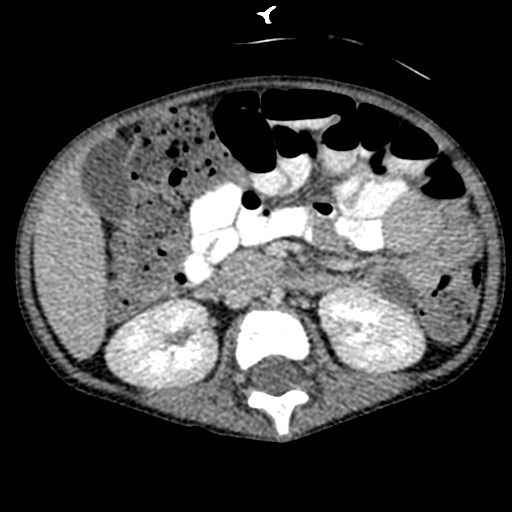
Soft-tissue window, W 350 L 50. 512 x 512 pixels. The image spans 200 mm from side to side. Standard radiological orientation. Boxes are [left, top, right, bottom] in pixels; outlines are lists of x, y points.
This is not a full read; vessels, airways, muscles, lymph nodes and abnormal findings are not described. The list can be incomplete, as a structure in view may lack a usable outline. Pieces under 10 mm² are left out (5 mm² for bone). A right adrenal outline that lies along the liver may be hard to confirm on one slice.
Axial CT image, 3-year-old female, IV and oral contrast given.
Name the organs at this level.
Spinal canal, liver, gallbladder, duodenum, small intestine, large intestine, right kidney and left kidney.
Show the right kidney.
Outline 178,299 196,302 207,313 217,342 212,371 200,381 174,388 139,387 114,375 104,358 112,335 142,312.
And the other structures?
- Spinal canal: [253, 360, 296, 391]
- Liver: outline 78,155 75,176 100,225 105,277 102,336 93,352 83,359 75,358 54,331 42,303 35,273 35,240 40,212 58,178
- Gallbladder: outline 109,136 120,139 127,150 126,166 132,187 133,204 128,218 123,221 113,221 101,216 86,196 80,178 80,168 87,149 95,141
- Duodenum: [217, 266, 345, 291]
- Small intestine: outline 280,87 311,88 346,96 387,110 424,129 439,142 459,172 466,198 463,210 449,228 414,249 368,253 353,248 314,247 297,239 283,239 242,247 207,280 195,286 179,285 175,272 185,262 190,250 189,209 192,201 225,182 236,180 242,184 245,180 214,132 210,107 227,92
- Large intestine: outline 193,102 203,105 210,131 233,166 234,174 204,187 186,201 186,243 184,253 173,270 173,291 111,323 108,315 111,232 133,216 137,205 130,131 149,116; outline 470,215 479,228 481,243 477,305 465,335 454,343 440,343 428,335 408,308 384,292 378,284 377,271 380,264 389,258 419,252 439,242
- Left kidney: outline 346,287 371,290 399,305 417,322 426,344 418,362 401,370 374,372 348,365 337,357 320,322 318,306 325,294
- Bones: outline 253,311 278,311 286,313 298,321 307,339 307,353 299,359 280,353 271,353 243,368 236,357 237,339 242,331 240,326 244,319; outline 293,390 302,391 307,396 307,399 302,403 296,404 292,408 288,418 286,433 279,433 276,426 276,420 267,410 263,407 252,407 248,403 248,400 254,392 262,392 271,396 279,397
- Skin surface: outline 298,77 325,78 358,86 410,108 446,134 467,155 485,181 507,240 508,285 495,328 475,362 454,381 434,391 289,441 240,439 172,423 93,397 63,381 34,344 20,312 14,283 14,244 18,224 30,191 46,165 63,146 92,124 146,100 212,82